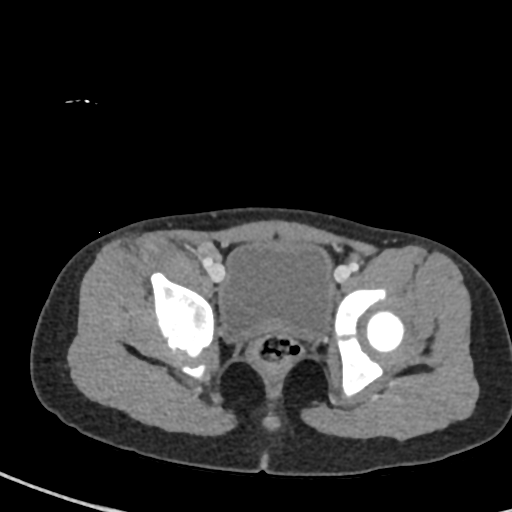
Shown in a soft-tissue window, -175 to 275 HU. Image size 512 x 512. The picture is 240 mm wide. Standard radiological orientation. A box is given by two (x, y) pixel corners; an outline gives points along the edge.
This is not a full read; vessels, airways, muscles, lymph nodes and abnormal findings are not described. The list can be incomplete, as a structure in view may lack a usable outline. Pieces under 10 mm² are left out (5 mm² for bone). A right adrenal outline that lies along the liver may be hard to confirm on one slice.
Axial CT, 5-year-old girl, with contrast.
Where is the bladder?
Outline (258, 242) (308, 243) (329, 254) (334, 295) (329, 329) (324, 337) (310, 337) (286, 324) (269, 323) (247, 330) (230, 343) (226, 341) (219, 311) (219, 288) (227, 276) (226, 258) (232, 250).
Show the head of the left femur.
Outline (381, 310) (386, 310) (396, 315) (400, 319) (404, 327) (401, 342) (397, 347) (390, 351) (380, 351) (376, 349) (371, 345) (367, 337) (367, 324) (369, 320) (375, 313).
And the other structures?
- Rectum: outline (270, 331) (280, 331) (290, 336) (299, 342) (306, 352) (303, 355) (292, 359) (281, 367) (272, 368) (258, 364) (247, 353) (246, 346) (252, 338)
- Remaining bones: outline (155, 273) (160, 273) (172, 283) (195, 292) (211, 308) (212, 338) (208, 345) (195, 356) (191, 356) (185, 350) (177, 347) (172, 349) (168, 345) (168, 339) (158, 324) (155, 312) (151, 281) (151, 277); (183, 365)-(204, 377); outline (375, 289) (384, 290) (385, 296) (382, 299) (379, 299) (371, 304) (357, 318) (354, 334) (345, 334) (339, 336) (336, 333) (335, 321) (338, 308) (345, 297) (357, 290); outline (352, 337) (357, 340) (361, 350) (381, 368) (382, 372) (379, 376) (360, 390) (351, 395) (347, 395) (342, 384) (343, 365) (338, 341) (347, 340)
- Body surface (skin): outline (244, 206) (290, 207) (332, 214) (422, 236) (463, 257) (488, 282) (510, 322) (510, 425) (473, 449) (431, 463) (384, 469) (349, 478) (289, 479) (215, 473) (159, 463) (96, 443) (53, 415) (34, 390) (30, 352) (40, 312) (69, 260) (92, 241) (134, 222)